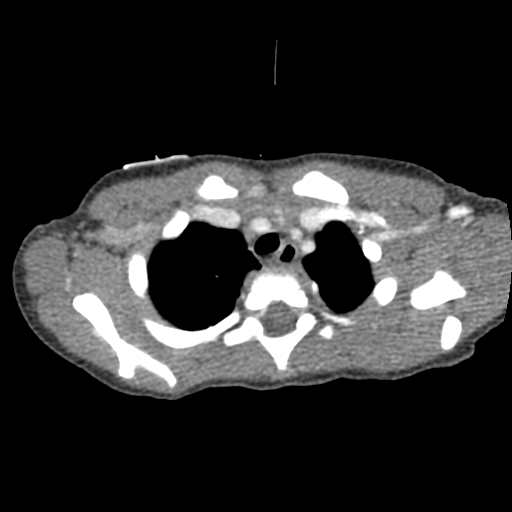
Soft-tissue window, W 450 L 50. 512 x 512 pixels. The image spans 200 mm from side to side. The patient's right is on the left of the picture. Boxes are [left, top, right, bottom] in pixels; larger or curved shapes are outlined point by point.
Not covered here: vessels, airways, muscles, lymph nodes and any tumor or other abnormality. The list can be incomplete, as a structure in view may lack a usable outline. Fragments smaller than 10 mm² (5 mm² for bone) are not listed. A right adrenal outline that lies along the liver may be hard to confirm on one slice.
CT, axial slice, male, younger than 2 years, with intravenous and oral contrast.
Outlined structures:
- Right lung: outline 193,223 235,231 257,265 241,278 233,306 225,316 199,329 185,329 166,317 154,302 148,266 154,251 163,242 177,240
- Vertebral canal: outline 274,302 279,302 290,306 295,315 292,328 285,334 278,336 272,336 269,334 263,323 263,314 266,307
- Esophagus: [275, 240, 299, 268]
- Left lung: outline 330,222 342,223 352,234 369,264 373,281 371,290 364,299 347,311 336,311 326,303 317,282 309,275 303,264 304,258 316,249 316,235
- Bone: outline 85,293 92,293 101,301 108,311 118,335 124,341 167,366 176,380 172,386 162,377 141,366 137,366 134,369 134,374 130,378 126,378 118,373 119,360 112,347 94,332 91,322 73,306 74,298; outline 134,254 140,254 145,260 147,284 142,297 136,294 129,282 128,264; outline 234,312 238,314 238,320 220,332 214,339 183,348 174,348 159,341 147,328 144,321 145,319 148,319 175,329 187,332 197,332 216,325; [163, 211, 189, 237]; outline 211,175 219,176 227,185 237,190 237,194 232,198 222,199 205,199 202,197 197,191 205,179; outline 303,313 311,314 314,317 315,323 289,353 285,369 278,368 272,355 261,342 253,336 245,341 232,345 228,345 224,342 224,336 239,328 247,317 251,316 258,320 263,328 263,334 265,336 277,338 294,331 298,319; outline 267,273 283,276 288,274 292,276 307,298 307,304 304,307 296,307 291,306 280,299 272,300 263,312 260,309 251,310 247,308 245,301 254,280 260,275; outline 311,171 318,171 322,173 325,176 336,181 344,188 348,196 347,203 344,207 331,201 304,195 301,196 294,193 293,185; [362, 239, 381, 261]; [373, 277, 396, 305]; outline 438,270 446,272 464,289 465,294 462,297 449,299 438,306 433,306 426,309 418,309 414,307 410,301 412,291 429,281; [440, 316, 461, 349]
- Body surface (skin): outline 312,152 353,153 410,162 510,209 507,213 511,231 511,282 507,302 510,308 461,361 391,380 345,380 277,389 215,388 178,398 151,398 124,393 98,381 49,348 25,320 13,284 14,262 22,242 36,227 70,210 108,173 134,162 171,155 281,157